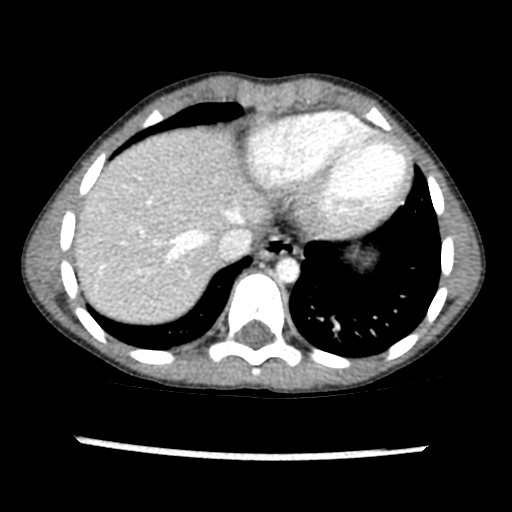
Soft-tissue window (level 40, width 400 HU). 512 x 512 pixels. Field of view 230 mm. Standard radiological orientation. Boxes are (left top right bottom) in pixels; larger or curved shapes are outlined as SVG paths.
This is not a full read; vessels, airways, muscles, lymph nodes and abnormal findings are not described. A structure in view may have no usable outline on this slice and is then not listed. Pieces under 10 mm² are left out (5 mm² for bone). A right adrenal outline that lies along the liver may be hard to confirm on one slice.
Axial CT image, 6 y, male, IV and oral contrast given.
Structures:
| Organ or tissue | Where |
|---|---|
| Vertebral canal | (241 322 269 348) |
| Right lung | outline M246 257L250 261L234 277L222 310L204 333L190 341L165 349L135 346L110 334L94 316L96 313L115 322L138 326L173 322L195 306L217 272Z; outline M205 102L235 103L241 107L242 112L237 117L227 121H218L210 124L180 126L149 133L143 136V134L152 127L179 111L189 106Z |
| Left lung | outline M416 168L425 178L440 238L439 279L423 318L408 334L376 354L344 356L315 346L299 332L289 308L290 293L300 275L306 248L319 246L337 254L360 273L370 270L380 255L374 239L404 204Z |
| Heart | outline M315 108L340 109L368 120L398 139L411 157V179L402 202L384 222L361 235L322 238L298 229L257 188L242 161L240 141L253 128L279 116Z |
| Esophagus | (260 237 296 259) |
| Liver | outline M190 127L219 128L232 134L241 172L271 212V224L263 231L239 226L222 234L216 243L217 264L209 281L194 303L177 317L151 324L112 318L88 300L78 279L74 234L80 212L100 174L118 156L148 137Z |
| Bone | (60 212 75 250); (61 261 77 297); (76 308 105 342); (80 154 104 194); (131 350 172 364); (144 110 162 126); outline M260 274L273 281L280 293L283 310L281 337L287 346L299 353V361L290 365L280 357L271 356L259 364H251L241 356L233 354L215 361L210 355V348L228 340L258 350L277 339L268 325L255 318L246 322L230 337L229 335V312L238 286L245 279Z; (252 369 259 375); (312 350 349 368); (366 108 390 129); (388 335 417 359); (428 176 444 214); (428 288 446 321); (441 238 453 274) |
| Body surface (skin) | outline M207 72L257 76L320 73L344 78L385 99L427 142L463 197L479 231L485 258L483 280L473 302L454 327L430 350L377 381L332 393L183 389L124 373L70 340L42 315L25 287L21 259L27 235L52 193L83 152L131 107L166 85Z |